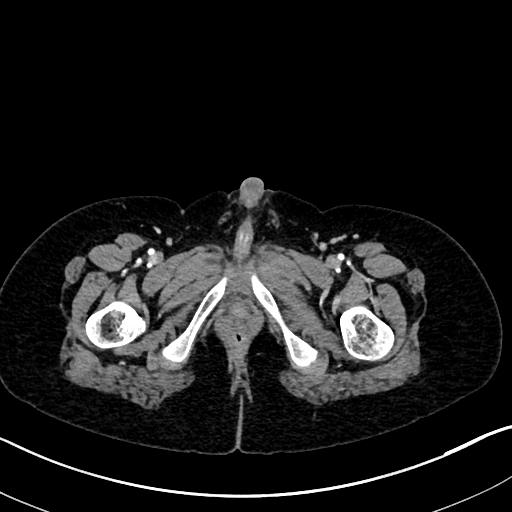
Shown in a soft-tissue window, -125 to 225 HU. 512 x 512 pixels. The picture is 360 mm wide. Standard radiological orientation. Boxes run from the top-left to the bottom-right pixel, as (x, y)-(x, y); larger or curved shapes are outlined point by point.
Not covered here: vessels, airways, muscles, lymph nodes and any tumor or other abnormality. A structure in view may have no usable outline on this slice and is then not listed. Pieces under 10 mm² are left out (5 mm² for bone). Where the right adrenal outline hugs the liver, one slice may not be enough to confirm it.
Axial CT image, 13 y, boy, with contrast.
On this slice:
Rectum at (231, 331)-(245, 346). Right proximal femur: (85, 302)-(144, 347); 9.7 cm². The left proximal femur is at (340, 307)-(393, 359); 10.4 cm². Other bones: outline (224, 278) (225, 285) (223, 293) (197, 329) (186, 355) (180, 361) (173, 361) (167, 358) (163, 354) (164, 349) (186, 330) (206, 295); outline (253, 276) (255, 276) (270, 293) (275, 302) (277, 311) (283, 324) (295, 336) (316, 351) (315, 358) (307, 365) (298, 365) (292, 359) (280, 323) (267, 310) (254, 293) (252, 286). Skin surface at outline (250, 179) (321, 208) (365, 204) (406, 212) (431, 222) (452, 237) (483, 275) (501, 320) (499, 360) (487, 382) (472, 395) (435, 415) (359, 443) (308, 453) (259, 455) (238, 451) (214, 457) (192, 452) (158, 451) (81, 431) (43, 415) (1, 385) (1, 281) (22, 253) (49, 226) (67, 214) (101, 200) (157, 196) (188, 204) (212, 192) (232, 190).